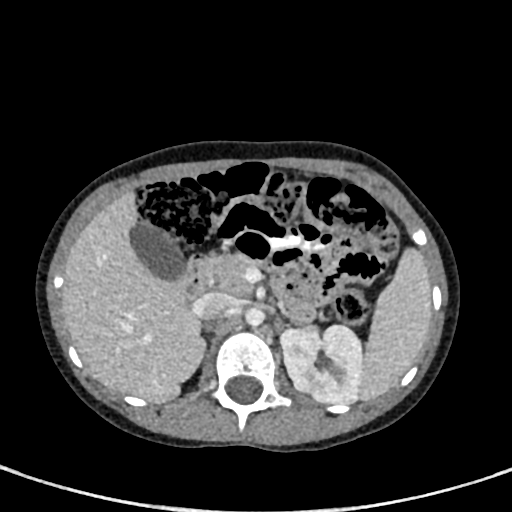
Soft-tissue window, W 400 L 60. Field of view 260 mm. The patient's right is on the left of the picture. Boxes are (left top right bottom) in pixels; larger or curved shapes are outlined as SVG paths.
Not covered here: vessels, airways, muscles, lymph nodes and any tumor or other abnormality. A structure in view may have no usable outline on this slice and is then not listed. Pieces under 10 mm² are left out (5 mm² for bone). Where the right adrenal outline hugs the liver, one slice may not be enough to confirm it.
Pediatric CT, axial slice, female aged 6, contrast given.
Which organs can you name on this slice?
Spinal canal, liver, gallbladder, spleen, pancreas, duodenum, small intestine, large intestine and left kidney.
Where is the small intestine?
Outline M242 200L260 205L284 227L306 222L362 238L374 254L388 262V268L369 287L348 284L340 288L333 294L331 302L319 309L313 321L295 325L290 322L286 306L274 295L266 273L256 261L239 251L231 240L216 237L215 229L222 215Z; 26.8 cm².
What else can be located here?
- Spinal canal: (225 375 263 404)
- Liver: outline M128 192L133 194L136 212L126 232L129 248L153 278L185 300L201 323L200 335L205 343L203 357L190 377L179 385L178 395L170 402L127 395L100 382L77 352L63 317L64 270L71 245L99 212Z; 46.8 cm²
- Gallbladder: (128 222 187 283); 6.0 cm²
- Spleen: outline M409 247L419 251L429 279L431 309L427 336L414 363L393 385L373 398L359 401L364 355L376 306Z; 17.1 cm²
- Pancreas: (203 253 254 297); 4.4 cm²
- Duodenum: outline M196 252H200L208 257V259H206L203 262L202 267V279L207 290L195 299L188 301L170 284L179 281L185 276L188 272V257Z; 2.6 cm²
- Large intestine: outline M245 160H259L284 170L292 181H304L313 175H330L363 186L383 203L398 228L396 256L386 259L375 253L363 237L316 225L299 212L291 223L284 225L265 207L248 198L231 204L217 220L210 239L189 252L183 251L162 229L137 218L135 190L138 186Z; (332 287 371 326); 38.3 cm²
- Left kidney: outline M333 324L349 328L361 345L360 383L356 399L350 404L322 403L308 393L296 389L284 363L280 337L291 327L303 330L313 337L317 348L314 366L320 370H331L333 364L322 350V335L325 329Z; 12.7 cm²
- Bones: (54 276 61 287); (69 347 81 366); (125 396 145 406); outline M237 334L256 336L268 347L274 363L273 384L275 390L280 396L290 401L289 405H270L264 409L251 411L241 429L236 412L231 408L224 407L214 395L219 387L217 371L219 351L229 338Z with a hole M240 373L253 375L263 384L262 394L252 404H238L231 400L224 391L223 386L227 379Z; (328 405 348 413); (402 367 416 385); (413 230 426 244); (432 287 441 309)
- Skin surface: outline M211 140H312L351 146L377 158L394 171L440 225L457 267V323L449 351L432 384L422 398L395 422L348 443L314 451L282 452L244 446L174 447L136 437L109 423L80 399L60 373L44 340L36 307L38 262L56 220L84 187L106 171L155 150Z